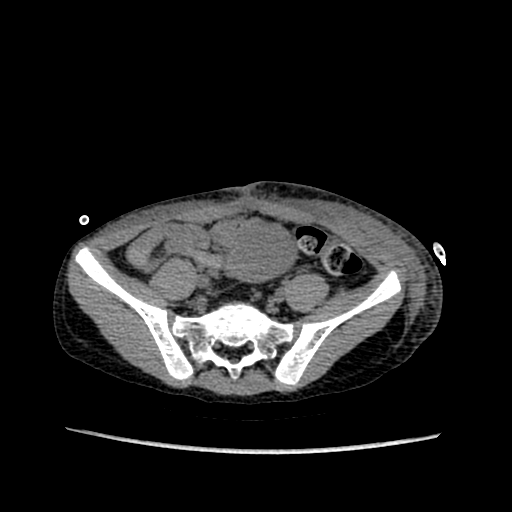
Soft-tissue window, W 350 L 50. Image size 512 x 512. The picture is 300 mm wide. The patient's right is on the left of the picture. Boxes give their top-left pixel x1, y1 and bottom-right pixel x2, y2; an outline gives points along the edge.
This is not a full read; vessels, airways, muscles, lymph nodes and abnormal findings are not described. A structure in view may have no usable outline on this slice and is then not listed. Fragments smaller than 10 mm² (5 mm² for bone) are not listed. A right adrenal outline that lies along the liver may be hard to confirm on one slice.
Axial CT image, 8-year-old female.
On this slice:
| Structure | Location |
|---|---|
| Small bowel | outline [237, 215, 252, 215, 283, 223, 291, 234, 297, 253, 292, 265, 275, 278, 250, 282, 201, 265, 181, 253, 174, 253, 151, 272, 139, 271, 126, 261, 125, 253, 132, 241, 158, 224, 188, 222, 207, 230, 217, 221] |
| Large bowel | outline [301, 224, 314, 225, 322, 228, 345, 242, 361, 257, 364, 262, 363, 269, 359, 273, 347, 276, 338, 276, 328, 272, 316, 256, 305, 252, 296, 243, 293, 230] |
| Bone | outline [84, 248, 122, 289, 144, 303, 165, 310, 170, 333, 177, 316, 199, 318, 226, 306, 243, 305, 278, 324, 290, 324, 291, 339, 283, 338, 276, 344, 277, 354, 273, 358, 262, 357, 244, 365, 236, 379, 234, 375, 230, 377, 231, 372, 224, 365, 218, 365, 211, 359, 196, 359, 190, 352, 190, 341, 184, 335, 172, 333, 192, 369, 185, 378, 174, 377, 139, 313, 94, 280, 76, 260] with a hole [218, 337, 231, 345, 250, 339, 255, 349, 233, 365, 211, 350, 210, 346]; outline [391, 272, 395, 273, 399, 282, 400, 288, 398, 291, 388, 298, 353, 314, 334, 327, 323, 339, 294, 383, 286, 383, 278, 379, 276, 370, 283, 357, 300, 336, 304, 324, 327, 321, 349, 312, 365, 301] |
| Body surface (skin) | outline [264, 180, 304, 184, 344, 196, 390, 218, 421, 241, 439, 269, 443, 302, 435, 328, 406, 360, 374, 381, 349, 391, 285, 403, 239, 405, 210, 403, 135, 385, 75, 359, 63, 348, 52, 316, 54, 287, 64, 257, 82, 237, 101, 224, 148, 204] |